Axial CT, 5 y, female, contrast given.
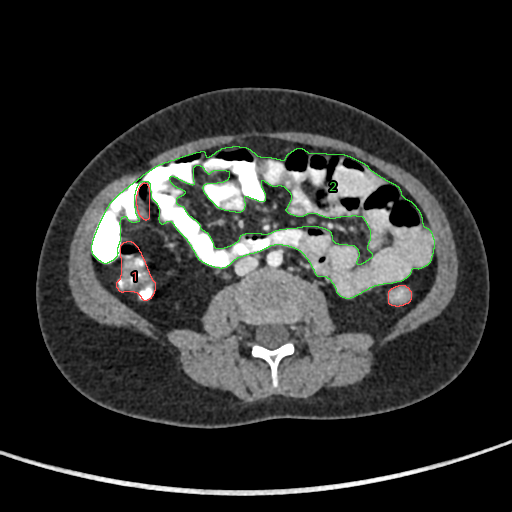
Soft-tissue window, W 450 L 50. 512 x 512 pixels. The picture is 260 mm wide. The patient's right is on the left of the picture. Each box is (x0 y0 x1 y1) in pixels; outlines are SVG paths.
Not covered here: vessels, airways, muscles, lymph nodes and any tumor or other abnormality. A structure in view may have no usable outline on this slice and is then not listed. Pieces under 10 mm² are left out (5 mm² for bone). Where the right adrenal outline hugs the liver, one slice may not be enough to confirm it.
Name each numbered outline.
1: large intestine
2: small intestine
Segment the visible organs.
[{"structure": "small intestine", "location": ["outline M232 146L246 147L258 156L281 160L294 149L302 148L309 153L344 154L364 163L398 186L401 194L419 210L423 225L431 231L434 239L430 262L421 268H413L401 281L375 285L350 298L340 296L328 278L315 274L299 250L287 245H271L238 257L226 267H214L198 259L170 221L159 222V209L151 198L147 181L138 184L134 195L139 221L131 222L125 216L120 220L117 256L103 263L92 254V240L106 208L130 184L164 162L200 151L208 157L221 148Z with a hole M196 165L208 174L214 170L229 172L226 180L206 183L202 187L207 197L224 210L242 211L245 196L264 201L263 180L272 186H283L290 193L291 199L285 209L290 214L316 213L329 218L361 216L370 230L367 249L372 256L358 264L359 252L354 245L336 243L329 230L318 226L279 229L267 234L245 233L233 244L216 248L208 233L176 202L185 191L169 179L173 176L192 185Z"], "area": "62.4 cm²"},
{"structure": "large intestine", "location": ["(116 241 155 300)", "(136 182 149 220)", "(388 285 411 306)"], "area": "6.2 cm²"},
{"structure": "bones", "location": ["outline M287 343H290L293 346L294 350L291 354L285 355L279 360L276 368L277 384L275 386L273 384L272 369L269 363L261 357L254 356L252 354V349L255 345H257L267 350H275Z"]},
{"structure": "skin surface", "location": ["outline M235 87L299 90L358 108L414 143L440 168L460 194L473 216L485 250L489 302L483 333L472 357L443 388L411 405L368 416L285 418L225 428L190 429L112 411L84 396L61 373L42 336L36 306V277L48 226L65 192L105 146L144 118L185 98Z"]}]